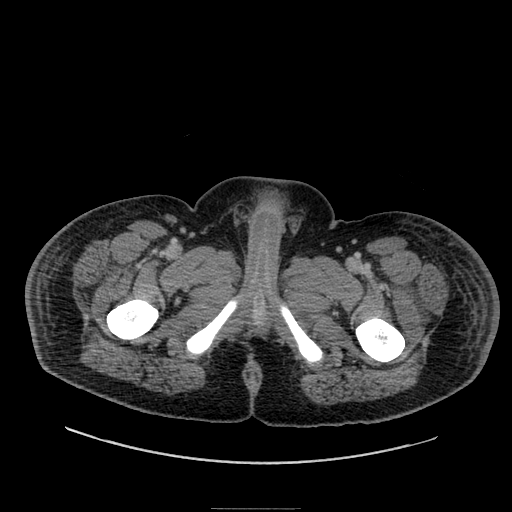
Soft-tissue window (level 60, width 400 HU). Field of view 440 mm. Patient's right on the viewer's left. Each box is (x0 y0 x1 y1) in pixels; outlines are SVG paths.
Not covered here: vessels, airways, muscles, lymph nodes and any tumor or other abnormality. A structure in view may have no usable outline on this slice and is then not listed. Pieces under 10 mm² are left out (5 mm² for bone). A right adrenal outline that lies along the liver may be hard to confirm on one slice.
Axial CT image, 15 y, male, with intravenous and oral contrast.
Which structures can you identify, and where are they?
Right proximal femur: (106 300 158 338). Left proximal femur: (356 318 404 362). The other bones are at outline M230 301H234L236 303L235 307L213 337L209 346L200 353L191 352L187 347V341L211 322Z; outline M282 307H285L290 312L304 333L319 348L321 351V357L318 360L309 361L302 355L299 350L298 343L282 314Z. The skin surface is at outline M238 176L304 182L318 190L336 215L344 220L391 211L425 216L468 242L489 270L499 299L497 331L477 376L452 395L396 419L337 426L276 427L256 419L215 423L145 413L75 387L40 365L32 344L24 289L37 254L62 227L93 208L125 198L163 194L193 202L214 185Z.